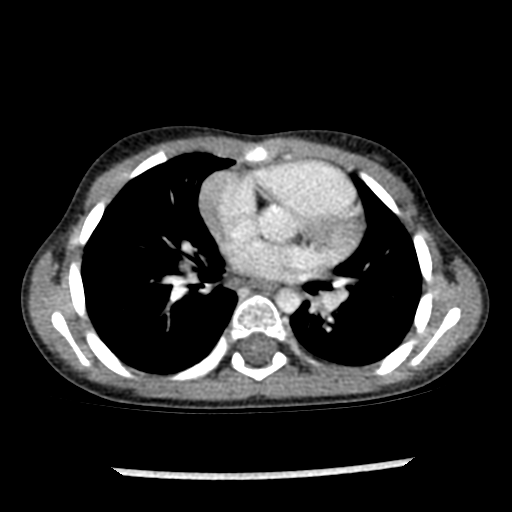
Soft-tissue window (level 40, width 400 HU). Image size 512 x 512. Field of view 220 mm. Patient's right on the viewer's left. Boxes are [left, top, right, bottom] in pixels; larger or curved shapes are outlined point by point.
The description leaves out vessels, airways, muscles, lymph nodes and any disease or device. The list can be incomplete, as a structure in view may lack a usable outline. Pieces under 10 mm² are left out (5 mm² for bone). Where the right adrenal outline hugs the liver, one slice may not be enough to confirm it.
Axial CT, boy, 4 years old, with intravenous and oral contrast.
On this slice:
Right lung: outline 193,153 206,153 232,161 227,167 205,177 197,194 199,215 219,256 216,265 218,277 213,281 202,281 199,267 209,266 210,259 183,239 178,248 177,273 166,275 160,281 171,287 169,306 192,290 204,296 217,287 234,292 236,301 227,324 204,357 174,372 144,371 117,356 92,323 82,280 84,249 107,207 126,184 172,158
Thymus: outline 225,170 232,170 237,175 225,185 217,197 215,212 223,233 222,241 219,242 208,225 203,213 201,207 201,195 203,186 206,181 215,173
Heart: outline 300,158 329,162 346,176 361,210 362,229 356,245 334,265 300,281 277,280 235,271 221,251 225,231 218,212 220,198 245,171
Spinal canal: [241, 332, 276, 364]
Esophagus: [249, 278, 277, 293]
Left lung: outline 357,182 364,184 406,231 415,252 421,283 413,318 397,345 375,361 354,365 332,361 309,350 296,336 290,319 306,303 307,313 318,318 326,332 331,332 340,318 340,307 350,296 350,288 362,281 357,275 342,275 337,271 359,248 368,229
Bones: outline 54,312 59,312 63,317 69,333 75,344 89,362 88,365 84,365 80,361 70,343 53,325 51,317; [68, 264, 84, 315]; [75, 203, 103, 243]; outline 88,333 94,334 103,343 117,359 120,365 129,374 128,376 115,372 106,366 99,359 89,346 87,340; [130, 152, 166, 176]; outline 222,338 225,340 225,350 217,363 211,369 195,377 185,379 174,378 180,373 199,364 207,358 213,352; [232, 296, 285, 339]; outline 277,352 281,353 285,357 285,362 280,367 260,380 237,370 232,363 233,355 235,353 238,353 241,356 245,367 250,369 262,369 272,364 272,360; [246, 147, 266, 160]; outline 363,173 374,180 384,189 393,200 398,212 392,210 372,190 363,179; [377, 341, 414, 374]; outline 454,307 458,308 460,311 460,316 458,320 438,338 423,358 418,363 413,365 411,361 427,345 440,327 448,312; [414, 235, 431, 280]; [415, 293, 432, 333]
Skin surface: outline 179,125 241,133 331,130 366,138 391,151 412,172 438,220 483,279 488,297 487,316 470,348 448,371 422,387 399,395 350,404 265,409 166,409 104,399 63,377 39,351 26,327 21,306 26,270 62,217 84,175 101,154 119,140 137,132